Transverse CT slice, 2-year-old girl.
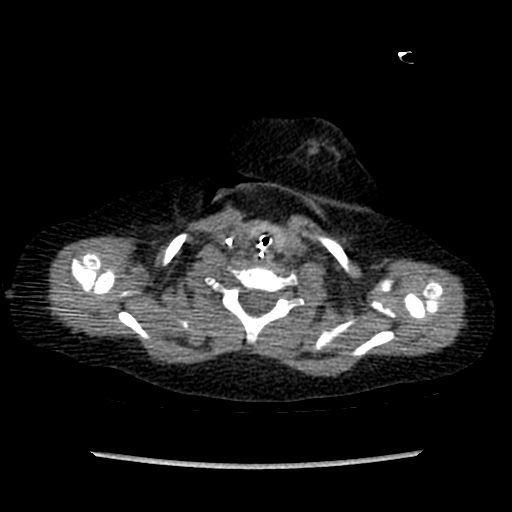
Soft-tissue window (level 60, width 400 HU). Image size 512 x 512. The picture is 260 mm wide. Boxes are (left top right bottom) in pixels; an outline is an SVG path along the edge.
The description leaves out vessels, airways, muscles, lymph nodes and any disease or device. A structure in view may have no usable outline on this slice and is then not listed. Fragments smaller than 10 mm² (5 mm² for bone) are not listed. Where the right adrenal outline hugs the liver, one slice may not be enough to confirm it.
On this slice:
Spinal canal at (240 291 276 317). Esophagus: (252 249 268 263). The bones are at outline M87 254H92L99 260V267L94 271L96 273L94 280L95 282L102 274L107 271H110L114 276L111 287L104 293H96L94 291L93 285L87 291L85 290L72 272L73 261L76 260L81 266H83L85 264L83 262V257Z; (119 312 147 337); (122 292 127 295); (164 234 185 263); outline M206 278H212L215 284L218 283L228 290L236 289L238 291L237 302L242 310L252 318H260L270 312L280 299L288 301L300 299L303 301V303L294 305L288 310L285 315L273 319L265 324L258 332L255 339L252 341L247 337L248 333L241 320L224 305V293L222 291L214 289L210 284L206 283Z; outline M253 268H262L269 270L277 277L284 279L288 278L293 274L295 276V279H291L290 283H286L278 289L269 291L261 288L248 287L237 277V275L233 271L234 270L240 272L242 270H248Z; outline M348 322L351 323L342 331L334 335L319 348L316 347L317 341L324 332H331L338 326Z; (321 238 347 269); (354 331 393 355); (372 302 394 316); (383 282 389 290); (405 294 424 318); (424 282 442 312). Skin surface at outline M266 117H316L334 124L348 138L371 175L381 207L428 234L481 276L493 301L494 327L487 347L477 360L461 371L439 379L349 396L289 403H243L175 393L120 371L86 365L38 347L17 331L10 316L6 291L22 250L35 235L50 226L87 214L116 198L161 182L189 175H219L225 166L228 142L235 131L252 120Z.